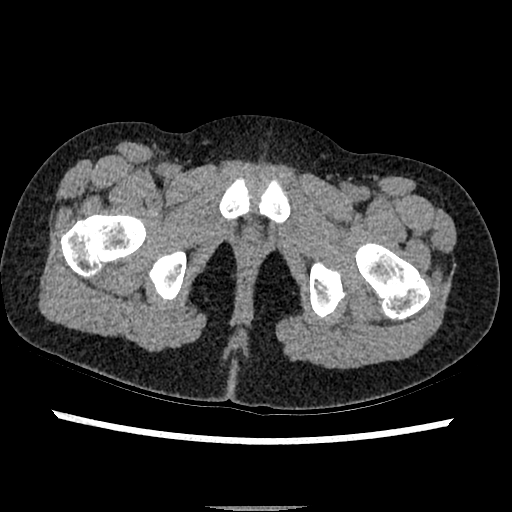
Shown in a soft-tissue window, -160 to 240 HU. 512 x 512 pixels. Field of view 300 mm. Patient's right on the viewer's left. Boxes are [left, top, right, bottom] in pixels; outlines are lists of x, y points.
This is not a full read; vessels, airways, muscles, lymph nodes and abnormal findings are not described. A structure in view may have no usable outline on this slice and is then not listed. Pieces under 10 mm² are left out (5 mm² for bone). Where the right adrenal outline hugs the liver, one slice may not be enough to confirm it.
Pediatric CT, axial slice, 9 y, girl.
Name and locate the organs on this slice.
| Structure | Location |
|---|---|
| Urinary bladder | outline 250,218 257,219 263,226 263,235 257,241 248,240 244,238 241,233 243,223; 1.5 cm² |
| Rectum | outline 244,269 250,270 253,274 251,288 246,296 242,296 239,291 239,276; 1.1 cm² |
| Uterus and cervix | outline 248,243 255,245 259,250 259,256 257,260 251,265 243,264 238,257 239,248 242,245; 1.4 cm² |
| Right proximal femur | outline 90,216 136,218 143,225 144,236 139,246 133,251 112,259 101,260 99,262 101,267 97,271 84,275 77,272 68,263 61,241 77,222; 12.0 cm² |
| Left proximal femur | outline 366,245 380,246 416,269 429,290 427,301 419,309 410,315 395,318 386,313 382,306 384,299 363,276 356,262 359,249; 11.2 cm² |
| Other bones | outline 179,251 183,252 186,258 182,283 178,292 173,298 164,298 156,290 149,273 154,264 161,257 165,255 171,255; outline 239,179 243,180 244,185 247,189 249,202 248,210 245,213 242,213 233,218 228,218 225,217 220,211 220,202 226,191 236,180; outline 273,181 275,181 281,189 287,200 290,210 289,215 281,222 278,222 267,215 261,213 259,207 259,204 262,200 262,195 270,183; outline 317,263 320,263 327,269 335,271 339,274 342,291 344,293 343,297 340,299 334,309 324,316 320,316 314,311 310,301 310,272 314,264 |
| Skin surface | outline 235,115 292,120 317,130 353,152 410,158 429,164 453,178 479,211 497,257 497,307 488,330 477,344 436,376 387,397 329,409 288,411 160,395 81,368 26,342 10,322 1,298 1,244 25,188 49,156 77,134 101,124 142,122 182,132 |